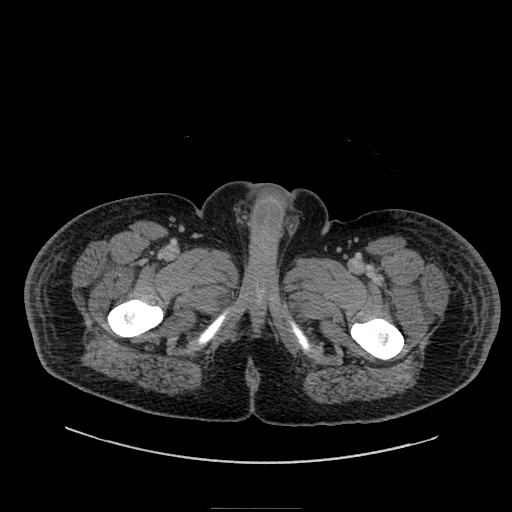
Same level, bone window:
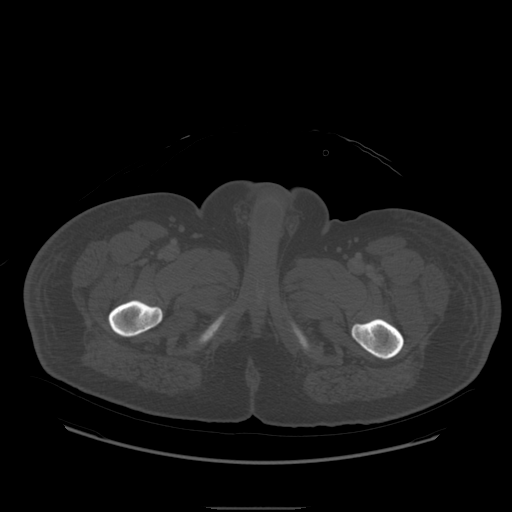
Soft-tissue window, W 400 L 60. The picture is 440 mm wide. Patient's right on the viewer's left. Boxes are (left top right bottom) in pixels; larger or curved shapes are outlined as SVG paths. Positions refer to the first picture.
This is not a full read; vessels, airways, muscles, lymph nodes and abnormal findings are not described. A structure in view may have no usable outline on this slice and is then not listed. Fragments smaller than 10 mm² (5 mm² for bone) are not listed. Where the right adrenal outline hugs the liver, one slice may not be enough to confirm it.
Axial CT image, 15 y, boy, IV and oral contrast given.
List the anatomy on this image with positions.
Upper right femur: (108 300 162 336); area 10.8 cm². Upper left femur at (351 319 404 358); area 11.0 cm². Remaining bones at outline M222 315L223 319L213 335L206 341L200 342L199 340L202 334Z; outline M293 325L300 331L305 338L307 343L306 348L300 343L294 331Z. Body surface (skin) at outline M235 181L267 182L285 188L309 190L320 198L336 220H352L367 212L395 208L425 214L460 234L489 268L501 308L497 332L476 376L452 395L388 421L292 427L266 423L255 417L238 421H202L155 415L87 393L51 375L36 353L24 306L26 276L46 241L74 217L106 202L163 192L199 204L220 186Z.